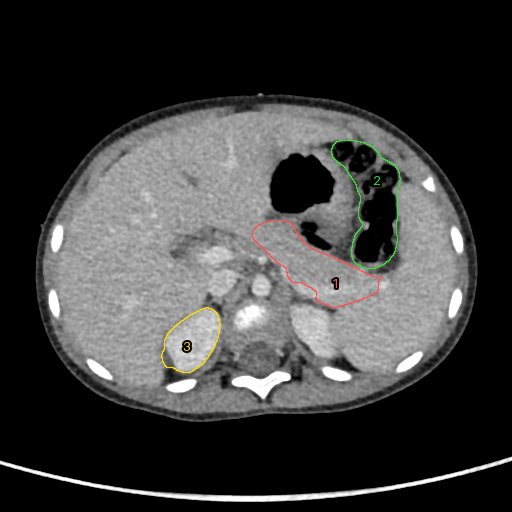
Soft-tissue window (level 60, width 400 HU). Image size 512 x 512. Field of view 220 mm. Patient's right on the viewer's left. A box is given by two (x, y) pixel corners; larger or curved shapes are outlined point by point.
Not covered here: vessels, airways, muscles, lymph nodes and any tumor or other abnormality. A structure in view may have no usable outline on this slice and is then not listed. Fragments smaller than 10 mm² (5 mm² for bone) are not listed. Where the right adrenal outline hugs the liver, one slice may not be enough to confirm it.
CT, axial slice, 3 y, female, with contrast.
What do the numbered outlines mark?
1: pancreas
2: large intestine
3: right kidney
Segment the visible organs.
| Label | Position |
|---|---|
| Liver | outline (248, 112) (315, 120) (343, 128) (352, 135) (300, 145) (279, 155) (265, 178) (265, 215) (247, 238) (212, 226) (184, 231) (175, 237) (170, 256) (211, 266) (205, 297) (198, 307) (165, 332) (159, 347) (161, 381) (156, 385) (126, 381) (89, 356) (68, 326) (61, 298) (59, 260) (72, 220) (97, 183) (140, 144) (177, 128); (234, 246)-(246, 261) |
| Right kidney | outline (205, 307) (211, 308) (217, 313) (220, 323) (218, 337) (212, 351) (201, 365) (190, 372) (182, 372) (172, 367) (166, 367) (162, 361) (161, 354) (167, 333) (181, 320) |
| Gallbladder | (176, 233)-(203, 256) |
| Right adrenal gland | (206, 298)-(221, 304) |
| Spinal canal | (240, 342)-(278, 375) |
| Pancreas | outline (271, 220) (290, 222) (302, 240) (312, 248) (368, 274) (380, 276) (378, 291) (337, 307) (320, 303) (316, 300) (313, 289) (300, 282) (292, 282) (286, 269) (253, 239) (252, 230) (258, 224) |
| Stomach | outline (296, 149) (311, 149) (325, 154) (348, 177) (352, 195) (351, 216) (349, 227) (340, 239) (336, 239) (315, 215) (284, 215) (274, 212) (268, 206) (266, 182) (269, 172) (282, 155) |
| Left adrenal gland | (285, 290)-(304, 306) |
| Left kidney | (290, 302)-(340, 357) |
| Small intestine | (296, 217)-(335, 252) |
| Large intestine | outline (348, 139) (369, 144) (382, 158) (395, 165) (399, 172) (396, 247) (390, 259) (375, 268) (361, 267) (351, 256) (354, 235) (362, 225) (358, 217) (360, 196) (345, 168) (331, 154) (332, 145) (336, 141) |
| Spleen | outline (407, 183) (415, 184) (429, 197) (443, 220) (453, 258) (453, 277) (447, 303) (434, 332) (421, 346) (388, 367) (360, 369) (338, 344) (332, 331) (332, 319) (339, 309) (361, 302) (390, 286) (402, 255) (399, 194) |
| Bones | (49, 290)-(59, 316); (51, 225)-(63, 251); (87, 359)-(112, 379); (167, 379)-(195, 392); outline (276, 371) (288, 373) (290, 378) (273, 385) (264, 397) (262, 397) (248, 387) (236, 386) (232, 383) (233, 379) (239, 376) (247, 375) (257, 379) (263, 379); (236, 304)-(264, 327); (323, 367)-(350, 380); (397, 351)-(422, 371); (423, 177)-(434, 191); (448, 289)-(462, 317); (451, 227)-(463, 252) |
| Skin surface | outline (230, 94) (299, 94) (358, 106) (388, 120) (413, 138) (443, 170) (471, 225) (477, 255) (477, 284) (463, 333) (446, 358) (427, 375) (388, 397) (345, 411) (259, 415) (197, 423) (170, 419) (111, 401) (89, 389) (61, 361) (42, 321) (35, 275) (40, 232) (57, 194) (91, 148) (125, 122) (177, 102) |